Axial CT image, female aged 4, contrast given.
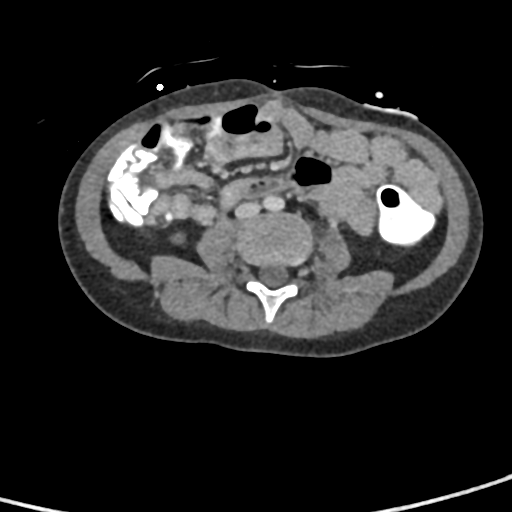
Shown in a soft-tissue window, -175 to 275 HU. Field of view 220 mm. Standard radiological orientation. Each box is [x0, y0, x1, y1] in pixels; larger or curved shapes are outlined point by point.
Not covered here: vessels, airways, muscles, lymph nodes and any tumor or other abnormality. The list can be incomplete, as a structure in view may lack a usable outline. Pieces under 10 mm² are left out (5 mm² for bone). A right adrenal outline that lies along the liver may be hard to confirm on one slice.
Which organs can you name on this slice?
Small intestine, large intestine and right kidney.
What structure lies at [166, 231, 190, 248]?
Right kidney.
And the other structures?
- Small intestine: outline 271,100 280,100 285,107 295,106 308,123 319,130 350,129 367,139 386,135 402,141 411,156 427,163 436,173 443,193 441,210 437,214 415,200 400,184 386,181 374,189 377,217 372,231 365,235 360,235 347,220 320,216 318,201 292,191 275,191 257,198 245,198 230,210 221,211 219,197 226,183 249,177 286,179 294,160 301,155 314,157 333,167 364,168 361,162 341,161 321,154 309,145 298,150 279,120 275,125 283,134 281,154 237,158 222,165 204,159 207,147 204,132 198,128 191,130 194,144 183,163 211,177 217,185 209,192 196,184 169,186 164,191 166,194 184,193 193,202 214,205 216,213 212,225 200,224 192,217 175,218 172,211 158,216 152,213 144,215 132,206 117,186 107,189 106,177 114,162 155,123 216,113 245,103 261,107 with a hole 164,147 175,152 173,165 169,169 157,167 154,170 155,184 139,188 138,174 157,159 158,150; about 41.2 cm² on this slice
- Large intestine: outline 113,187 116,188 123,195 130,206 136,212 143,217 152,215 155,218 157,224 131,226 126,222 119,222 113,216 108,206 108,193 110,189; [165, 213, 172, 221]; outline 383,184 400,186 417,204 435,216 434,226 418,245 414,247 397,245 381,237 378,231 379,206 375,193 377,188; about 6.8 cm² on this slice
- Skeleton: outline 250,281 258,282 269,290 277,290 287,285 294,285 297,288 297,292 295,295 287,297 281,302 272,320 269,322 266,320 266,311 262,301 254,292 250,291 246,286
- Outer skin contour: outline 216,80 325,88 352,98 366,108 419,120 446,142 475,185 483,216 483,233 479,254 467,282 455,300 432,323 401,339 355,353 335,357 298,357 152,337 121,325 88,298 68,266 58,231 60,198 72,167 86,148 119,118 173,90